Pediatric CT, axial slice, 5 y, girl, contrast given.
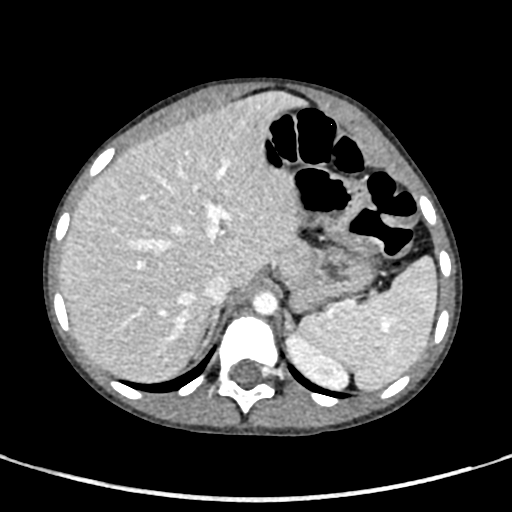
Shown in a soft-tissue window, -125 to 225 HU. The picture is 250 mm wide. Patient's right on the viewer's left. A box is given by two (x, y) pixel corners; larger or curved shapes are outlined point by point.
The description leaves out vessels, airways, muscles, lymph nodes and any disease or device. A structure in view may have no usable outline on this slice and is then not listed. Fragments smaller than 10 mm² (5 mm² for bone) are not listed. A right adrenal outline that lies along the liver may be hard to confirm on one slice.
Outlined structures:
| Structure | Location |
|---|---|
| Liver | outline (267, 91) (286, 93) (307, 102) (277, 112) (266, 123) (262, 133) (262, 155) (266, 166) (289, 177) (297, 218) (295, 233) (244, 286) (236, 288) (219, 274) (207, 281) (205, 293) (209, 311) (188, 361) (176, 374) (157, 381) (135, 381) (108, 371) (80, 345) (63, 294) (64, 245) (80, 200) (116, 159) (136, 145) |
| Right lung | outline (203, 362) (204, 365) (200, 372) (190, 381) (184, 383) (176, 389) (170, 389) (168, 391) (152, 391) (143, 387) (151, 386) (153, 384) (163, 384) (165, 382) (171, 382) (187, 374) |
| Right adrenal gland | outline (216, 306) (219, 308) (219, 315) (213, 333) (205, 348) (197, 357) (193, 359) (192, 356) (197, 341) (210, 314) |
| Spinal canal | (233, 359)-(261, 388) |
| Large intestine | outline (307, 106) (320, 108) (332, 115) (338, 125) (358, 141) (365, 158) (366, 166) (363, 172) (347, 174) (329, 165) (307, 162) (287, 165) (281, 169) (269, 167) (264, 149) (266, 127) (277, 115) (295, 112); outline (378, 169) (389, 173) (402, 189) (408, 190) (413, 195) (419, 213) (418, 221) (413, 226) (414, 237) (409, 249) (403, 256) (393, 259) (383, 257) (371, 241) (353, 237) (348, 233) (350, 221) (368, 203) (365, 179) |
| Pancreas | (274, 239)-(311, 287) |
| Left adrenal gland | (282, 310)-(299, 335) |
| Left kidney | outline (291, 334) (297, 334) (303, 337) (341, 366) (348, 374) (347, 383) (342, 388) (331, 388) (315, 382) (303, 373) (293, 362) (286, 349) (286, 339) |
| Stomach | outline (305, 165) (322, 168) (362, 186) (366, 201) (347, 222) (345, 233) (368, 242) (376, 253) (378, 266) (373, 279) (363, 289) (294, 313) (289, 306) (292, 286) (315, 255) (333, 245) (321, 225) (305, 226) (299, 219) (291, 175) |
| Left lung | outline (294, 372) (310, 384) (317, 387) (318, 390) (311, 389) (302, 382) (300, 382) (295, 377) |
| Spleen | outline (423, 256) (432, 260) (436, 277) (435, 307) (427, 340) (404, 372) (380, 387) (362, 389) (355, 383) (355, 374) (309, 340) (299, 324) (309, 314) (328, 313) (340, 306) (372, 299) (387, 290) (406, 268) |
| Skeleton | (54, 294)-(68, 330); (56, 213)-(69, 239); (90, 148)-(113, 175); (111, 382)-(140, 399); (179, 376)-(202, 395); outline (249, 316) (261, 320) (269, 327) (277, 356) (271, 366) (244, 357) (229, 367) (226, 374) (227, 379) (243, 390) (251, 390) (260, 384) (265, 384) (273, 390) (270, 397) (256, 400) (245, 412) (233, 397) (222, 395) (219, 392) (222, 384) (219, 349) (232, 322); (312, 393)-(337, 406); (381, 376)-(408, 398); (419, 196)-(435, 224); (435, 311)-(448, 342); (439, 251)-(450, 275) |
| Outer skin contour | outline (238, 77) (277, 77) (317, 84) (340, 92) (368, 108) (391, 130) (414, 161) (449, 222) (461, 266) (461, 307) (453, 340) (426, 385) (401, 407) (378, 419) (306, 436) (205, 434) (166, 427) (140, 418) (103, 397) (74, 369) (56, 340) (44, 300) (44, 247) (56, 208) (75, 175) (105, 140) (152, 105) (192, 86) |